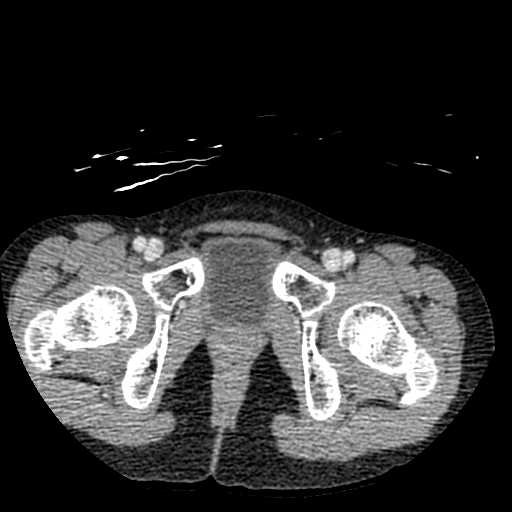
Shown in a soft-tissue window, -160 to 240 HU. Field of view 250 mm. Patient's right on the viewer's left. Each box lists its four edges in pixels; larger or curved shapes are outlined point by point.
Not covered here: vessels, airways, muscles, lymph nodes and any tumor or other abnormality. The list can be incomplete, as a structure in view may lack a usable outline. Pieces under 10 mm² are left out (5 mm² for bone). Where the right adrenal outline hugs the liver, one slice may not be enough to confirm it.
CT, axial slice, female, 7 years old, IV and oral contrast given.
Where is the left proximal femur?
Outline (364, 302) (380, 303) (389, 308) (415, 346) (422, 346) (435, 364) (436, 378) (432, 388) (411, 402) (402, 400) (402, 396) (409, 390) (407, 378) (403, 374) (372, 367) (340, 343) (338, 328) (344, 313) (351, 306).
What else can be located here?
- Urinary bladder: outline (226, 240) (262, 242) (276, 251) (268, 278) (271, 308) (266, 318) (259, 323) (228, 323) (213, 318) (208, 312) (206, 255) (214, 242)
- Right proximal femur: outline (95, 285) (119, 286) (131, 296) (137, 309) (136, 324) (131, 334) (120, 340) (67, 348) (54, 340) (49, 351) (49, 367) (38, 367) (24, 344) (24, 334) (30, 322) (39, 312) (55, 312) (87, 294)
- Other bones: outline (161, 313) (166, 314) (168, 319) (167, 348) (159, 378) (149, 403) (142, 408) (134, 407) (125, 400) (122, 381) (126, 374) (128, 361) (132, 355) (138, 350) (143, 349) (152, 339) (156, 330) (156, 319); outline (190, 258) (196, 258) (201, 265) (203, 273) (202, 285) (195, 293) (179, 297) (172, 304) (170, 309) (167, 310) (160, 306) (144, 288) (142, 284) (143, 277) (146, 274) (156, 272); outline (283, 262) (289, 262) (319, 279) (332, 283) (335, 291) (330, 302) (324, 304) (319, 310) (307, 317) (304, 317) (292, 301) (287, 301) (279, 297) (272, 286) (272, 274); outline (306, 320) (316, 322) (314, 330) (315, 347) (318, 353) (336, 372) (337, 386) (340, 394) (339, 403) (331, 416) (325, 419) (316, 419) (313, 417) (308, 410) (306, 401) (302, 361) (303, 323)
- Skin surface: outline (228, 190) (277, 194) (361, 229) (424, 242) (456, 259) (479, 286) (493, 327) (489, 358) (456, 414) (407, 461) (370, 479) (323, 489) (256, 490) (208, 481) (144, 481) (120, 472) (86, 447) (63, 424) (38, 390) (20, 355) (1, 301) (1, 249) (29, 227) (49, 218) (73, 214) (141, 215) (197, 196)